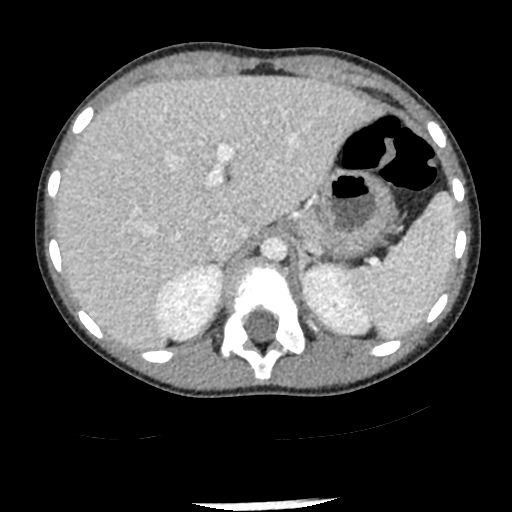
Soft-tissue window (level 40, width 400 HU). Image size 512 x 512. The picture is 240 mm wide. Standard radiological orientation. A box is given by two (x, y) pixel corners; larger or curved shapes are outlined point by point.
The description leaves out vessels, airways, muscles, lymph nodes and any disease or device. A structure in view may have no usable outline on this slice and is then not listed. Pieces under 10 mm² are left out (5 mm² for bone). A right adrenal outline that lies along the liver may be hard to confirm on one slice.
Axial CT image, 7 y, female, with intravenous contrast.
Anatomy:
Spinal canal at (244, 308)-(278, 342). The liver is at outline (204, 76) (317, 78) (351, 88) (379, 103) (383, 111) (349, 131) (339, 141) (322, 181) (293, 210) (226, 259) (196, 261) (169, 275) (157, 290) (153, 310) (153, 326) (165, 345) (155, 350) (135, 349) (108, 334) (84, 309) (72, 289) (57, 237) (56, 206) (60, 179) (80, 134) (108, 104) (148, 82). Spleen: outline (443, 189) (451, 193) (457, 216) (454, 251) (443, 288) (413, 329) (400, 337) (380, 339) (375, 331) (374, 318) (354, 284) (351, 269) (380, 265) (433, 195). Stomach: outline (335, 169) (357, 170) (375, 175) (388, 188) (394, 206) (395, 219) (388, 234) (363, 254) (348, 260) (341, 260) (336, 256) (320, 210) (322, 192) (329, 174). Pancreas at (296, 203)-(329, 256). Large intestine: outline (390, 112) (404, 117) (437, 150) (439, 175) (435, 183) (423, 191) (397, 189) (372, 171) (338, 165) (340, 148) (345, 138) (354, 130). The left adrenal gland is at outline (295, 240) (299, 241) (301, 247) (310, 257) (321, 262) (320, 264) (312, 262) (308, 263) (303, 270) (303, 274) (300, 280) (298, 280) (298, 256) (294, 244). The right kidney is at outline (199, 263) (215, 263) (221, 268) (222, 284) (217, 303) (208, 321) (197, 334) (185, 341) (172, 341) (165, 338) (156, 327) (155, 315) (160, 290) (176, 273). The left kidney is at outline (318, 265) (344, 265) (349, 268) (351, 283) (371, 319) (372, 326) (366, 334) (338, 333) (325, 326) (315, 316) (302, 293) (302, 279) (310, 267). Bones at (48, 171)-(60, 196); (49, 240)-(61, 271); (73, 108)-(93, 133); (78, 311)-(102, 337); (142, 350)-(172, 362); outline (255, 267) (269, 267) (282, 276) (295, 305) (297, 322) (303, 337) (303, 349) (299, 353) (284, 350) (276, 338) (279, 316) (261, 304) (241, 317) (242, 327) (247, 336) (242, 344) (244, 350) (254, 351) (262, 358) (271, 350) (280, 353) (271, 367) (269, 377) (262, 379) (256, 377) (254, 369) (244, 357) (232, 350) (226, 356) (222, 352) (224, 329) (236, 311) (234, 305) (238, 288) (245, 276); (372, 340)-(400, 356); (427, 294)-(447, 322); (428, 122)-(445, 147); (452, 178)-(464, 201); (455, 231)-(466, 257). Skin surface at outline (186, 42) (224, 42) (258, 48) (322, 47) (355, 54) (399, 77) (443, 120) (461, 150) (473, 180) (480, 217) (480, 251) (473, 286) (460, 315) (446, 335) (417, 361) (381, 381) (334, 395) (194, 397) (166, 391) (123, 371) (88, 347) (66, 323) (46, 287) (36, 254) (36, 198) (48, 154) (74, 110) (105, 79) (144, 54).